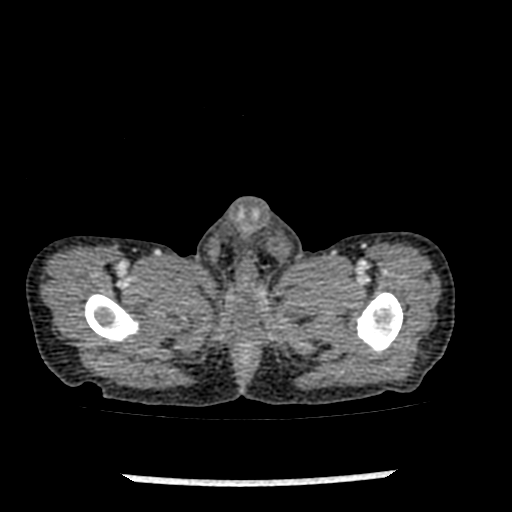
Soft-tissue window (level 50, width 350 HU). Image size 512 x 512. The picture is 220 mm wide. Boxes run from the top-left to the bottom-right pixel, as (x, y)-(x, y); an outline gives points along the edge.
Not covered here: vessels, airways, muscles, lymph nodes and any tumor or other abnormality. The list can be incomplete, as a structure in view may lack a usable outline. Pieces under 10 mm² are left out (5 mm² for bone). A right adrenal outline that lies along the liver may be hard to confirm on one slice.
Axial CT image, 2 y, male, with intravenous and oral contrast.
Outlined structures:
- Upper right femur: (84, 294)-(138, 341); area 3.1 cm²
- Gonads: (205, 238)-(221, 263); (265, 235)-(293, 260); area 1.6 cm²
- Upper left femur: (357, 293)-(402, 349); area 3.3 cm²
- Body surface (skin): outline (244, 198) (266, 204) (311, 251) (370, 232) (409, 232) (426, 238) (439, 249) (453, 280) (453, 328) (445, 350) (416, 386) (401, 393) (333, 405) (290, 407) (240, 399) (188, 409) (118, 401) (98, 389) (68, 383) (53, 373) (36, 344) (26, 301) (28, 271) (44, 248) (70, 236) (115, 236) (154, 242) (192, 254) (200, 238) (218, 217)